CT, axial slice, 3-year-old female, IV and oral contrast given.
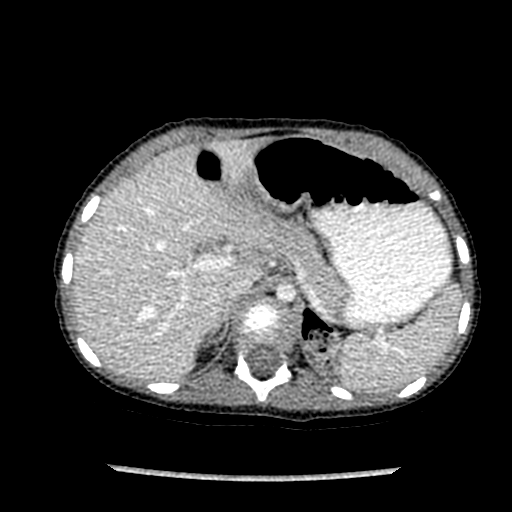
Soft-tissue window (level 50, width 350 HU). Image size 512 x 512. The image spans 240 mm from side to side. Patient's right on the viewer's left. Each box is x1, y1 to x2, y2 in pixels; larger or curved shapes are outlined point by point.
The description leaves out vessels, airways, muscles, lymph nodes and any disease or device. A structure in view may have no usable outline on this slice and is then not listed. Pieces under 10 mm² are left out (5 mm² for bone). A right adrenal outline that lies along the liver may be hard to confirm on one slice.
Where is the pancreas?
Outline [285, 226, 299, 228, 311, 236, 325, 261, 347, 291, 349, 297, 341, 309, 341, 315, 335, 315, 323, 305, 302, 266, 278, 245, 276, 233].
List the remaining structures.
Liver: outline [252, 138, 265, 140, 249, 158, 249, 184, 258, 199, 279, 220, 272, 233, 271, 252, 264, 268, 249, 289, 220, 309, 211, 326, 197, 340, 191, 369, 184, 375, 168, 380, 150, 380, 110, 369, 82, 336, 71, 289, 75, 253, 99, 203, 137, 168, 163, 152, 197, 141]
Large intestine: x1=194 y1=147 x2=222 y2=181; x1=295 y1=298 x2=342 y2=377
Right adrenal gland: outline [246, 295, 245, 298, 239, 304, 234, 306, 229, 312, 230, 322, 226, 335, 219, 343, 205, 351, 222, 331, 222, 326, 212, 338, 202, 344, 208, 334, 216, 325, 223, 312, 228, 307]
Spinal canal: x1=245 y1=340 x2=280 y2=375
Stomach: outline [292, 134, 323, 138, 359, 150, 386, 164, 425, 194, 443, 223, 453, 249, 450, 275, 431, 301, 401, 327, 361, 329, 347, 323, 345, 314, 353, 293, 330, 261, 327, 246, 312, 226, 308, 208, 298, 204, 288, 213, 277, 213, 253, 184, 252, 159, 257, 149, 278, 137]
Small intestine: x1=284 y1=212 x2=304 y2=225
Spleen: outline [453, 281, 461, 291, 457, 325, 451, 345, 437, 365, 391, 393, 359, 393, 340, 384, 340, 355, 350, 340, 369, 333, 394, 334, 404, 330]
Skeleton: x1=62 y1=254 x2=72 y2=282; x1=78 y1=338 x2=99 y2=365; x1=82 y1=196 x2=99 y2=221; x1=148 y1=382 x2=177 y2=393; outline [240, 357, 246, 363, 249, 374, 259, 382, 264, 382, 272, 379, 275, 376, 276, 372, 283, 365, 286, 367, 290, 375, 287, 378, 287, 381, 274, 386, 267, 393, 265, 398, 263, 400, 260, 400, 258, 399, 256, 392, 245, 381, 240, 379, 235, 372]; x1=247 y1=306 x2=274 y2=329; x1=332 y1=387 x2=350 y2=399; x1=399 y1=377 x2=425 y2=397; x1=456 y1=237 x2=468 y2=262; x1=458 y1=303 x2=470 y2=332
Outer skin contour: outline [194, 117, 348, 122, 395, 138, 427, 163, 451, 193, 467, 224, 475, 249, 480, 288, 479, 314, 471, 341, 457, 366, 437, 388, 409, 405, 380, 414, 288, 421, 201, 414, 151, 405, 113, 391, 84, 368, 68, 346, 56, 312, 54, 258, 64, 225, 84, 190, 117, 154, 154, 128]